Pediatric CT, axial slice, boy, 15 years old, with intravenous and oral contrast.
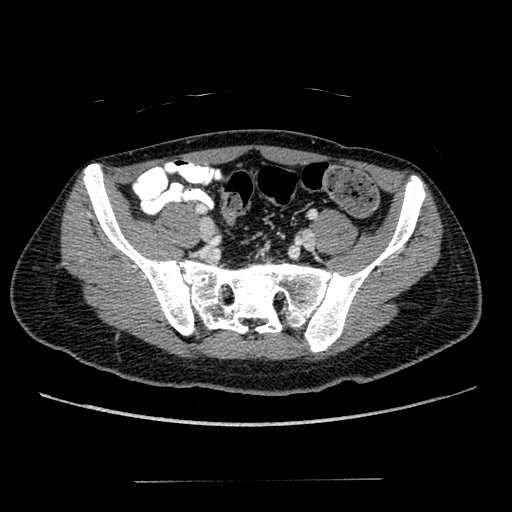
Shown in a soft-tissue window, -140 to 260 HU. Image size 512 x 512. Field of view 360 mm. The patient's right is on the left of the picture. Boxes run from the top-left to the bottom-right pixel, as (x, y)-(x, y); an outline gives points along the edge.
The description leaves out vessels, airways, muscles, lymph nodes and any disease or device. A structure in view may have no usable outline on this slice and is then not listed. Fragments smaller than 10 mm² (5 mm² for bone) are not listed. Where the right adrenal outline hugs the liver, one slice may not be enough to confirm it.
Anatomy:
| Label | Position |
|---|---|
| Small intestine | outline (174, 159) (183, 159) (213, 167) (220, 172) (218, 180) (208, 187) (215, 195) (217, 201) (215, 207) (211, 209) (205, 203) (191, 199) (170, 200) (156, 214) (148, 214) (141, 209) (141, 200) (132, 188) (133, 182) (148, 168) |
| Large intestine | outline (317, 161) (350, 166) (367, 173) (380, 192) (376, 211) (366, 218) (355, 218) (325, 193) (306, 192) (299, 186) (285, 207) (274, 205) (256, 189) (247, 214) (230, 226) (222, 218) (219, 209) (221, 183) (230, 171) (246, 168) (254, 172) (260, 165) (270, 163) (299, 172) (304, 165) |
| Bones | outline (91, 164) (99, 166) (118, 227) (139, 254) (158, 263) (174, 260) (178, 266) (187, 260) (228, 271) (292, 264) (341, 276) (353, 275) (366, 268) (389, 245) (399, 220) (406, 185) (412, 176) (421, 181) (425, 196) (409, 237) (364, 278) (351, 301) (341, 333) (324, 350) (315, 352) (310, 348) (305, 333) (316, 310) (311, 311) (301, 326) (291, 327) (280, 313) (287, 304) (285, 297) (279, 297) (281, 289) (273, 295) (271, 304) (282, 327) (278, 332) (259, 332) (256, 328) (268, 322) (267, 318) (260, 317) (239, 317) (238, 322) (247, 327) (243, 333) (209, 328) (190, 299) (193, 329) (187, 335) (178, 331) (165, 316) (143, 271) (110, 241) (102, 229) (83, 179) (84, 170) with a hole (223, 284) (229, 285) (234, 292) (232, 304) (217, 299) |
| Skin surface | outline (245, 129) (288, 130) (319, 136) (347, 146) (384, 152) (421, 169) (457, 218) (477, 264) (482, 308) (471, 333) (451, 347) (389, 377) (368, 383) (341, 383) (314, 393) (294, 395) (252, 395) (205, 387) (145, 385) (80, 363) (37, 342) (26, 333) (10, 303) (12, 273) (28, 240) (81, 166) (96, 158) (168, 140) |